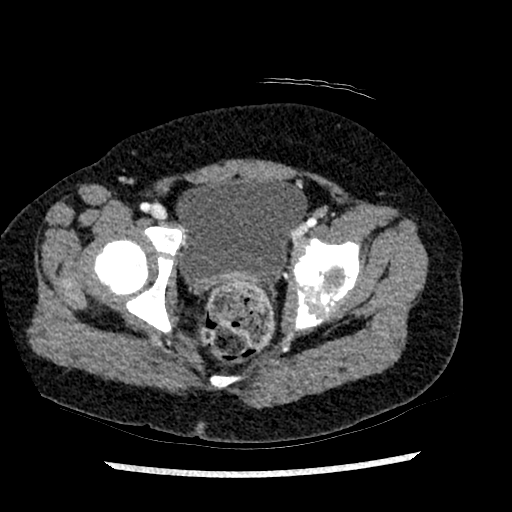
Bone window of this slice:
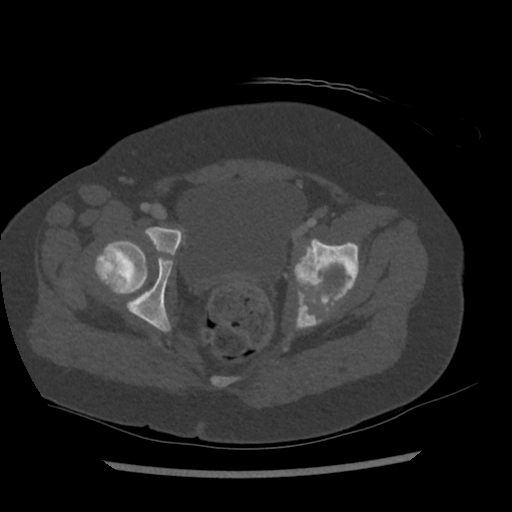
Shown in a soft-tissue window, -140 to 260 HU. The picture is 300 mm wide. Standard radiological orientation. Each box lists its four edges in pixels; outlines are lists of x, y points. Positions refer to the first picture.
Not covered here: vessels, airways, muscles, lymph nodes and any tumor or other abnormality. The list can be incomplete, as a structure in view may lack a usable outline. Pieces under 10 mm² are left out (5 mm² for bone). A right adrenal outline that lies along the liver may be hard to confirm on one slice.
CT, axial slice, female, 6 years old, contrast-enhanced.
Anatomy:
| Structure | Location |
|---|---|
| Bladder | outline (229, 180) (289, 183) (304, 193) (308, 207) (285, 243) (285, 265) (275, 276) (232, 269) (199, 281) (188, 280) (179, 270) (179, 256) (186, 235) (177, 212) (178, 199) (188, 188) |
| Rectum | outline (231, 280) (252, 282) (265, 291) (273, 309) (275, 328) (270, 343) (256, 357) (241, 364) (224, 365) (206, 352) (200, 332) (210, 292) (219, 284) |
| Uterus with cervix | outline (231, 271) (245, 271) (262, 276) (267, 281) (267, 284) (265, 286) (262, 286) (248, 279) (234, 278) (220, 281) (204, 291) (200, 291) (197, 288) (199, 283) (220, 274) |
| Head of the right femur | outline (113, 240) (133, 242) (143, 251) (147, 259) (146, 280) (139, 288) (129, 294) (119, 294) (112, 291) (98, 279) (95, 272) (94, 264) (98, 252) (103, 246) |
| Remaining bones | outline (160, 257) (169, 258) (172, 261) (171, 271) (167, 278) (164, 292) (164, 305) (170, 325) (170, 328) (167, 331) (160, 330) (153, 326) (132, 313) (126, 306) (129, 300) (148, 290) (155, 283) (158, 275) (158, 259); outline (155, 226) (175, 228) (181, 232) (181, 242) (173, 254) (171, 255) (157, 250) (145, 233) (145, 230) (147, 228); left=211, top=376, right=234, bottom=386; outline (314, 238) (326, 244) (339, 245) (346, 242) (356, 244) (359, 270) (353, 286) (330, 305) (327, 311) (318, 303) (307, 302) (309, 311) (319, 319) (319, 322) (298, 328) (296, 326) (298, 292) (302, 288) (296, 280) (294, 267) (305, 253) (306, 246) |
| Body surface (skin) | outline (265, 102) (309, 104) (359, 123) (404, 161) (453, 224) (462, 247) (463, 313) (455, 349) (439, 377) (412, 402) (347, 429) (309, 439) (252, 445) (182, 438) (142, 427) (101, 421) (68, 411) (52, 402) (37, 387) (26, 367) (1, 298) (1, 231) (40, 194) (137, 132) (195, 112) |